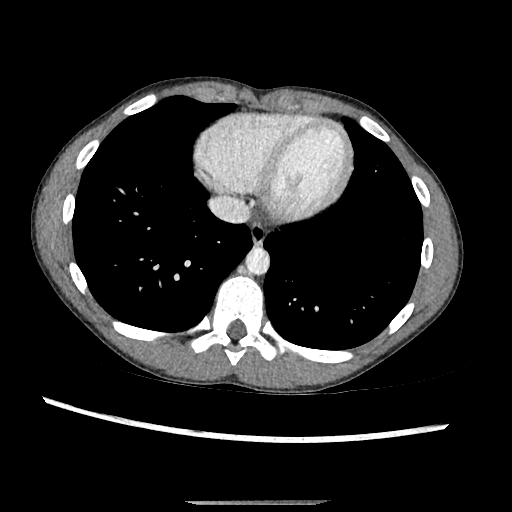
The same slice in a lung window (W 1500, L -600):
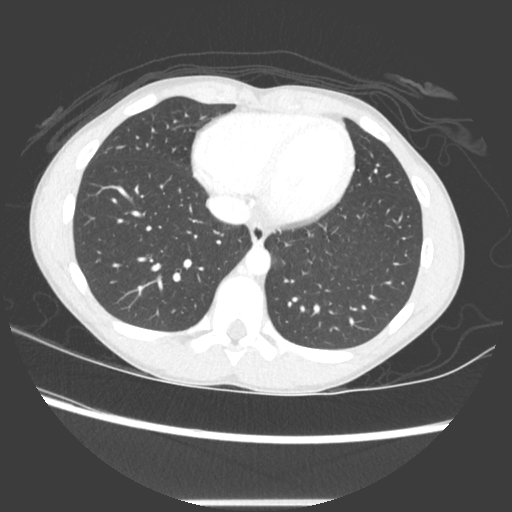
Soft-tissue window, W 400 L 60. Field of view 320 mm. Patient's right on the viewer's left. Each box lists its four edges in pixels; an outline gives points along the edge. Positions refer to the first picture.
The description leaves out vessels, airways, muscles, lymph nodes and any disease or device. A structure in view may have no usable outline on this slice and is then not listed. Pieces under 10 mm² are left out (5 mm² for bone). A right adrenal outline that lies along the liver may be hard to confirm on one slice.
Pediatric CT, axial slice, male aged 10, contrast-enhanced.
Outlined structures:
| Organ or tissue | Where |
|---|---|
| Right lung | outline (171, 96) (185, 96) (204, 104) (234, 106) (196, 133) (191, 145) (191, 171) (208, 194) (205, 200) (207, 209) (222, 222) (244, 224) (251, 237) (251, 246) (219, 282) (207, 312) (194, 325) (180, 331) (159, 331) (127, 323) (109, 313) (97, 301) (76, 260) (72, 221) (84, 169) (106, 137) (127, 118) with a hole (112, 185) (118, 185) (128, 195) (124, 196) with a hole (185, 259) (192, 261) (188, 268) (183, 266); about 107.3 cm² on this slice |
| Heart | outline (241, 110) (320, 115) (340, 123) (351, 143) (353, 168) (336, 202) (311, 219) (281, 225) (255, 221) (230, 223) (217, 217) (207, 205) (210, 193) (193, 171) (194, 142) (209, 123); about 60.3 cm² on this slice |
| Spinal canal | left=227, top=320, right=245, bottom=339 |
| Esophagus | left=250, top=224, right=267, bottom=245; about 1.1 cm² on this slice |
| Left lung | outline (346, 118) (380, 140) (399, 161) (421, 208) (423, 238) (413, 288) (391, 320) (364, 343) (343, 349) (321, 349) (285, 339) (272, 324) (264, 292) (271, 258) (264, 241) (269, 234) (283, 228) (317, 220) (340, 200) (354, 171) (354, 146) (343, 121); about 87.2 cm² on this slice |
| Skeleton | left=62, top=194, right=74, bottom=223; outline (71, 263) (74, 263) (78, 267) (85, 279) (86, 286) (83, 292) (78, 289) (72, 279) (69, 271); outline (94, 140) (98, 142) (95, 151) (88, 161) (82, 167) (78, 168) (76, 166) (78, 154) (87, 144); outline (114, 322) (120, 322) (137, 328) (163, 333) (163, 335) (157, 336) (148, 341) (130, 338) (118, 332) (114, 327); outline (150, 95) (153, 95) (155, 97) (155, 100) (148, 107) (131, 114) (127, 114) (124, 112) (124, 110) (128, 106); outline (236, 277) (252, 281) (261, 292) (262, 315) (258, 333) (275, 349) (276, 353) (270, 360) (266, 359) (254, 346) (243, 347) (240, 344) (239, 341) (247, 334) (247, 329) (239, 318) (232, 320) (227, 325) (225, 332) (229, 341) (226, 345) (213, 343) (200, 352) (196, 352) (191, 346) (194, 340) (213, 330) (213, 318) (219, 291) (224, 283); left=192, top=317, right=209, bottom=331; left=225, top=350, right=245, bottom=365; outline (266, 322) (269, 322) (273, 330) (283, 340) (291, 344) (317, 350) (348, 352) (351, 354) (351, 357) (344, 361) (328, 363) (308, 359) (287, 347) (281, 352) (278, 341) (270, 334) (263, 331); outline (364, 116) (375, 122) (388, 135) (389, 139) (385, 141) (368, 131) (360, 123) (360, 120); outline (410, 303) (413, 304) (413, 309) (408, 318) (395, 331) (390, 333) (390, 323) (400, 311); outline (414, 176) (419, 178) (428, 189) (430, 199) (428, 205) (426, 206) (420, 201) (414, 189) (412, 184) (412, 178); left=421, top=238, right=433, bottom=267 |
| Outer skin contour | outline (193, 76) (227, 78) (258, 88) (317, 88) (359, 100) (385, 119) (430, 168) (449, 198) (463, 248) (461, 274) (449, 302) (407, 343) (342, 385) (305, 395) (277, 395) (235, 385) (182, 385) (160, 379) (127, 362) (87, 327) (59, 297) (38, 263) (30, 231) (32, 204) (46, 170) (58, 153) (86, 125) (134, 92) (157, 82) |